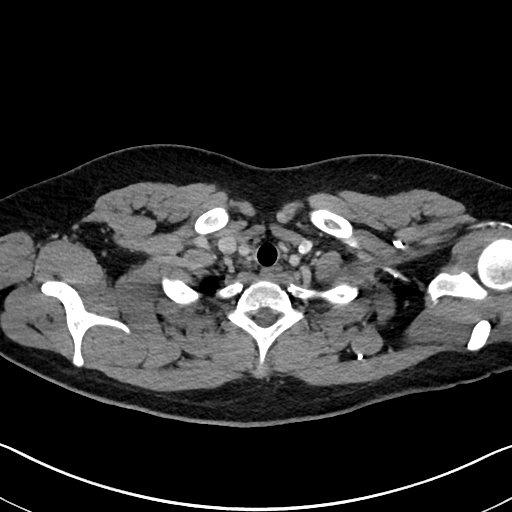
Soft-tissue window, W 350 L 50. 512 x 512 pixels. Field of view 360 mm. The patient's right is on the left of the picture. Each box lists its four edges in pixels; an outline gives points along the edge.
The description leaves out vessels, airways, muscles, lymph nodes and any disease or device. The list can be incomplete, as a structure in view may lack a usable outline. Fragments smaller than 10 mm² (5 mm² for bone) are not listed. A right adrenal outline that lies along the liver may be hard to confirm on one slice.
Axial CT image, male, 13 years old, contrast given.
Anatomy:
[{"structure": "vertebral canal", "location": ["left=253, top=308, right=277, bottom=327"]},
{"structure": "esophagus", "location": ["left=259, top=264, right=282, bottom=279"], "area": "area 1.3 cm²"},
{"structure": "bone", "location": ["outline (49, 281) (62, 282) (72, 288) (79, 296) (83, 308) (88, 313) (117, 321) (123, 324) (128, 330) (126, 331) (120, 327) (108, 324) (91, 325) (86, 329) (81, 337) (80, 354) (83, 362) (80, 365) (76, 364) (74, 362) (74, 339) (67, 325) (64, 304) (57, 297) (44, 293) (41, 288)", "left=163, top=279, right=197, bottom=303", "left=195, top=208, right=227, bottom=234", "left=220, top=282, right=241, bottom=296", "outline (259, 282) (274, 284) (286, 293) (291, 284) (313, 292) (306, 297) (299, 296) (289, 301) (291, 308) (301, 314) (301, 317) (274, 338) (262, 360) (260, 359) (260, 348) (256, 339) (229, 318) (237, 309) (238, 302) (244, 292) with a hole (267, 305) (285, 314) (268, 328) (257, 326) (243, 313) (247, 310)", "left=312, top=209, right=351, bottom=238", "left=322, top=285, right=356, bottom=303", "left=429, top=272, right=486, bottom=300", "left=468, top=320, right=490, bottom=349", "left=478, top=239, right=511, bottom=288"]},
{"structure": "body surface (skin)", "location": ["outline (148, 144) (193, 146) (264, 168) (299, 166) (356, 154) (402, 155) (444, 164) (510, 186) (510, 371) (446, 389) (403, 395) (340, 415) (266, 427) (230, 427) (168, 419) (103, 403) (2, 358) (0, 198) (105, 154)"]}]